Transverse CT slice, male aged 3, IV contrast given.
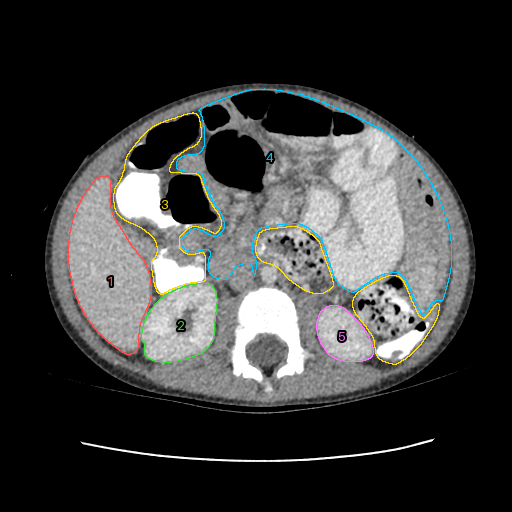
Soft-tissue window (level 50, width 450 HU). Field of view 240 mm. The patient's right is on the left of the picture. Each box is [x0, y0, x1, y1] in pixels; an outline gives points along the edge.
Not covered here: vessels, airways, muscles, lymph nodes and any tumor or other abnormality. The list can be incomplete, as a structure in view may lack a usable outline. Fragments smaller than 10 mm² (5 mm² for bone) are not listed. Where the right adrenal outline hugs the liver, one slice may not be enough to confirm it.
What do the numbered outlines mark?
1: liver
2: right kidney
3: large intestine
4: small intestine
5: left kidney
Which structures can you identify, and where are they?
- Liver: outline 100,176 110,179 113,216 144,260 150,277 151,296 139,326 138,347 131,354 108,342 89,322 76,298 69,271 68,239 72,219 85,191
- Small intestine: outline 264,88 302,94 352,114 392,136 421,166 439,198 451,240 451,268 443,299 433,302 423,315 405,279 397,272 382,274 354,292 343,288 333,276 320,238 298,223 270,225 256,232 252,243 256,260 254,275 251,265 243,263 225,279 213,277 208,271 210,252 207,249 188,251 181,246 182,237 193,228 216,236 224,227 202,175 176,168 178,158 196,154 204,145 203,121 198,110 233,94
- Large intestine: outline 192,112 199,117 201,137 197,144 173,160 169,170 200,176 207,196 219,214 221,226 216,233 192,226 179,237 179,247 184,252 204,253 205,280 186,283 160,294 154,286 151,270 156,243 143,229 116,213 113,193 122,175 126,156 139,138 160,122; outline 286,226 303,228 319,241 333,281 333,286 329,290 323,293 306,291 289,280 277,267 263,262 257,257 255,245 259,232; outline 388,275 396,275 403,280 421,317 423,318 436,303 439,304 437,318 421,344 396,364 377,357 373,338 352,307 353,297 358,291
- Right kidney: outline 196,283 207,283 216,293 214,335 211,343 201,353 186,359 162,362 148,358 144,354 144,343 141,340 146,315 168,292
- Left kidney: outline 329,305 338,305 345,308 361,324 369,336 373,347 373,354 370,358 362,361 343,361 332,357 326,352 318,338 316,322 320,311
- Bones: outline 264,287 283,292 293,303 297,316 299,344 305,356 303,370 300,373 294,372 291,375 278,377 278,370 287,363 288,345 275,333 257,333 245,345 245,356 248,363 261,373 262,378 259,381 245,378 241,374 237,376 233,372 232,351 236,342 236,328 240,324 238,320 240,305 249,292; [266, 382, 271, 392]
- Skin surface: outline 247,82 283,82 321,88 381,116 411,137 436,161 463,204 471,228 475,257 473,289 465,315 448,344 425,368 382,393 336,405 281,407 222,405 153,393 128,385 99,367 76,345 56,314 46,280 46,238 56,204 80,164 120,131 174,102 212,91 214,87